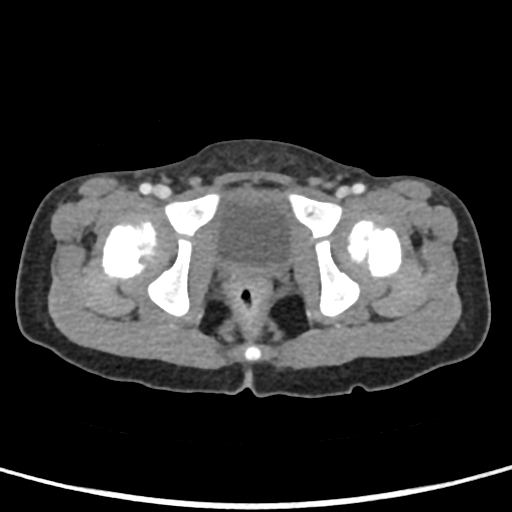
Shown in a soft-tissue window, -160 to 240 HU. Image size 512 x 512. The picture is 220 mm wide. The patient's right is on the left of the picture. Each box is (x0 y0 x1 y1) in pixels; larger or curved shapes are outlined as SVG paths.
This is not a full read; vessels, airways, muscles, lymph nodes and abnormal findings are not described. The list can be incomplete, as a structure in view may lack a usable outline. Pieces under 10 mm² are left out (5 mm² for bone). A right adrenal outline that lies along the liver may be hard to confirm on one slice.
Transverse CT slice, male aged 2, with contrast.
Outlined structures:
[{"structure": "urinary bladder", "location": ["outline M240 188H274L285 195L291 215L293 240L292 259L287 266L260 272L226 267L219 263L217 226L222 201L227 192Z"]},
{"structure": "rectum", "location": ["(228 274 271 330)"]},
{"structure": "right femoral head", "location": ["outline M123 220H149L155 226L159 239V251L151 266L142 274L131 279L112 278L103 271L101 264L105 240L111 229Z"]},
{"structure": "left femoral head", "location": ["outline M363 219L381 221L395 232L401 250V266L395 276L388 279H376L359 270L352 263L346 249V240L353 226Z"]},
{"structure": "other bones", "location": ["outline M180 239L188 241L191 247L186 286L189 305L187 311L178 316L171 314L159 306L150 297L148 287L165 271L173 266L178 256V241Z", "(165 194 218 235)", "(246 347 259 358)", "(290 194 341 237)", "outline M326 240L329 242L330 256L337 269L355 282L359 288V293L355 301L333 316L324 314L320 309L322 286L316 245Z"]},
{"structure": "skin surface", "location": ["outline M250 137L297 144L375 174L424 178L453 193L467 209L483 253L490 319L479 347L460 361L394 387L325 397H294L167 391L109 379L66 361L26 336L16 316V277L30 222L49 192L79 176L167 164L218 142Z"]}]